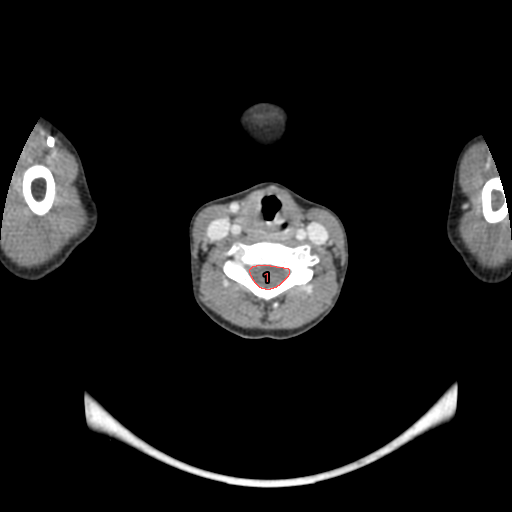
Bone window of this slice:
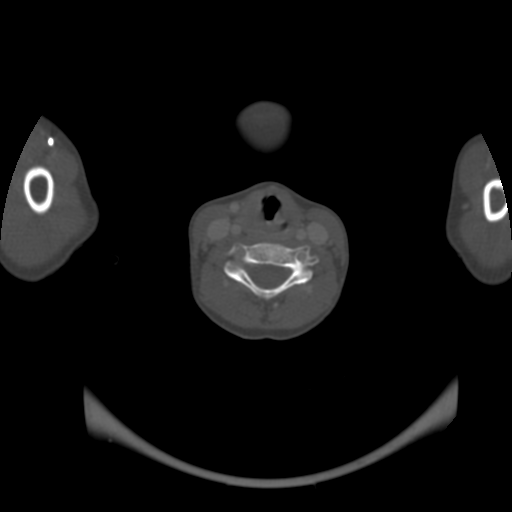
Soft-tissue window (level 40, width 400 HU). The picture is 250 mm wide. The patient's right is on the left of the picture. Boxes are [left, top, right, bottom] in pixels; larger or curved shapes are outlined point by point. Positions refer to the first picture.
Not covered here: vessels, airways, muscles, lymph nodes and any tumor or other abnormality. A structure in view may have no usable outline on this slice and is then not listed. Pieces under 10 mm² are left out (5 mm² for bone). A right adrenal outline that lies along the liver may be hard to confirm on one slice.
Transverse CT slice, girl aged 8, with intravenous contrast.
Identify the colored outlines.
1: vertebral canal
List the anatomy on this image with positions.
Vertebral canal: [249, 265, 289, 289]
Bone: [22, 166, 55, 214]; outline 259,242 275,243 290,248 309,246 309,254 316,256 318,259 316,263 306,267 312,271 311,278 304,284 294,285 277,295 266,298 255,294 244,285 228,277 223,270 228,261 235,262 244,269 252,281 261,288 274,288 288,277 291,273 289,268 272,264 249,264 241,258 242,254 239,249 229,253 235,244 250,246; [481, 178, 507, 222]
Body surface (skin): outline 46,124 59,130 75,149 93,199 96,218 88,236 63,263 43,276 25,278 1,267 1,208 30,136 39,126; outline 261,185 284,188 328,209 341,223 347,242 345,276 334,305 314,326 286,338 250,338 227,330 201,308 191,281 190,226 195,214 213,200; [239, 103, 289, 151]; outline 472,143 481,144 489,153 510,206 511,271 509,278 499,281 487,281 473,273 453,246 447,229 456,164 462,151